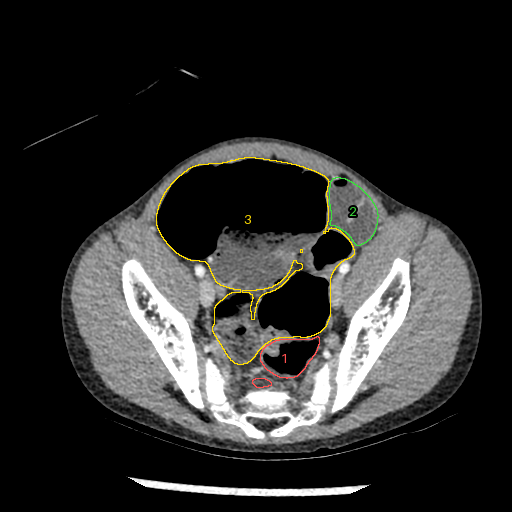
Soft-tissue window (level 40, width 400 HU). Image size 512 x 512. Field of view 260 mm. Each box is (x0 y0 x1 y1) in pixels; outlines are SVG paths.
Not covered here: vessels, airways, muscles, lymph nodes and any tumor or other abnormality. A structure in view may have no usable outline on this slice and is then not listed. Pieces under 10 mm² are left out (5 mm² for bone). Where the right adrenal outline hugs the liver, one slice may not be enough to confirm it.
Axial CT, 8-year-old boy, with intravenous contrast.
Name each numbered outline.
1: rectum
2: small bowel
3: large bowel
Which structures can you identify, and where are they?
| Organ or tissue | Where |
|---|---|
| Large bowel | outline M244 157L296 164L324 175L329 181L325 230L331 227L340 230L351 242L354 254L342 261L331 275L330 316L320 332L307 337L272 339L250 361L237 364L225 353L212 326L215 305L227 294L240 290L217 283L204 261L190 260L176 253L161 236L156 225V213L166 189L188 168Z with a hole M294 260L302 267L280 286L259 297L252 319L250 306L253 297L242 291L272 287L287 275Z |
| Rectum | (252 378 271 387); (260 336 319 378) |
| Small bowel | (329 177 378 245) |
| Bone | outline M132 259L139 263L155 288L188 323L196 352L198 389L203 403L201 408L188 400L151 340L129 311L123 291L122 268Z; outline M208 360L215 366L224 381L223 394L225 401L238 416L249 411L270 415L288 412L295 418L301 416L304 420L312 419L315 414L305 404L311 401L316 383V374L326 365L329 369V395L323 405L324 409L314 423L296 426L283 436H273L271 432L287 424L291 419L288 415L277 417L247 415L245 420L263 433L261 438L251 437L239 426L220 421L214 415L215 411L211 409L212 403L207 399L205 383L206 363Z; (246 391 288 409); outline M396 258L409 265L410 297L405 317L348 402L332 411L337 393L335 378L339 355L352 317L385 279Z |
| Body surface (skin) | outline M248 137L282 139L317 150L398 201L442 221L461 239L479 279L481 329L475 357L466 377L437 409L403 427L343 447L297 454L243 453L191 443L130 421L102 405L85 387L70 360L61 320L64 279L77 249L98 226L202 150L225 140Z |